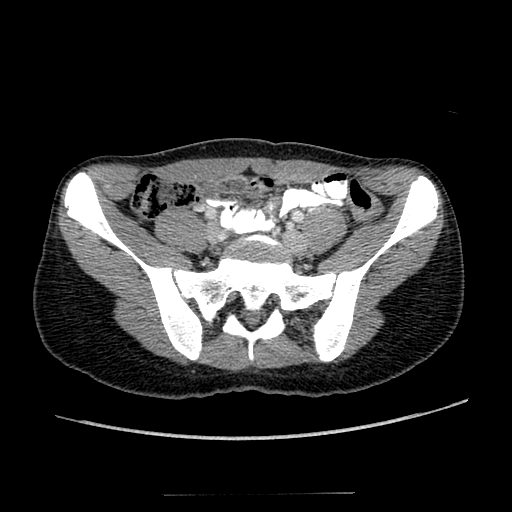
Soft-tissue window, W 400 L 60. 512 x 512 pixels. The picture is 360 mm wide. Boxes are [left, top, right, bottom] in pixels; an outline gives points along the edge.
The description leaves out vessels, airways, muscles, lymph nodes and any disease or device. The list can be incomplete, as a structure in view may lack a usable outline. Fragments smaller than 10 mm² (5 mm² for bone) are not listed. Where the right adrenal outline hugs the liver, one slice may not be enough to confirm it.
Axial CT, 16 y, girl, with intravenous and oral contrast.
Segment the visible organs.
Small intestine at outline 144,171 196,185 214,184 236,175 268,177 279,185 310,184 330,172 343,171 346,173 345,200 340,207 309,205 296,209 285,215 272,231 237,234 220,227 219,213 210,205 168,207 151,220 140,217 130,207 130,201. The large intestine is at outline 353,176 357,177 382,203 382,211 371,221 359,222 354,216 347,191 348,179. Bones: outline 81,172 91,180 104,217 116,237 145,264 168,267 173,273 180,269 197,273 213,271 221,260 228,257 256,263 287,263 300,276 331,272 337,276 343,271 361,267 389,239 400,219 411,184 419,176 431,182 438,204 436,216 431,221 392,244 370,264 360,280 353,319 343,349 333,359 322,360 314,340 314,327 329,305 330,297 304,308 286,310 281,306 280,297 272,292 259,307 249,308 238,291 235,297 228,293 221,308 210,319 204,317 193,297 182,299 198,318 202,330 201,349 193,360 178,351 170,341 150,279 143,268 121,248 68,215 64,204 66,189 73,177; outline 276,310 281,315 283,328 280,333 274,337 267,339 259,337 253,340 251,343 253,350 252,359 250,359 248,355 248,345 250,341 245,336 239,334 231,334 223,329 228,318 232,316 247,331 254,332 263,326; [247, 235, 276, 244]. The skin surface is at outline 220,138 300,142 370,158 413,160 428,168 447,193 457,221 463,255 463,306 457,325 444,344 422,363 390,381 361,391 321,397 258,391 177,400 143,397 108,387 55,358 43,344 36,327 33,286 52,203 63,177 77,164 97,156 150,154.